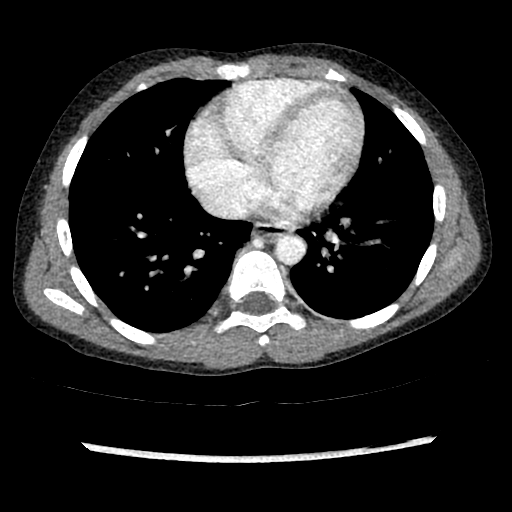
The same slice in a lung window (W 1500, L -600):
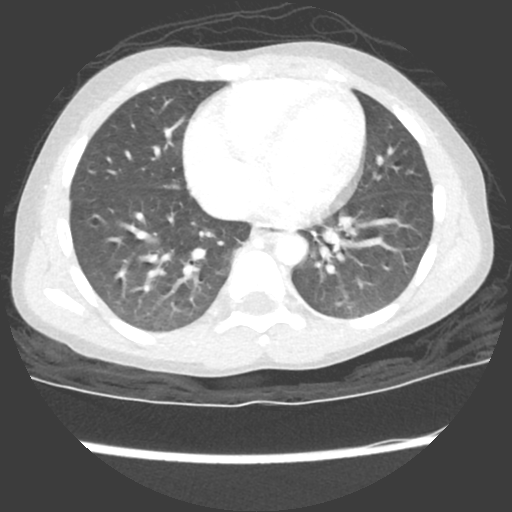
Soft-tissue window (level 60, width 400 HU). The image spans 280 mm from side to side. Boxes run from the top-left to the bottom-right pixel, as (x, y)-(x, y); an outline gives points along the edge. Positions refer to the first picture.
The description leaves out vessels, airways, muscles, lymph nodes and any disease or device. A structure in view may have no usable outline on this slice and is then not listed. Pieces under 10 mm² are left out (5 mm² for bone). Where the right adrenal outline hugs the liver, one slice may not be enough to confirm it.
CT, axial slice, boy aged 9, IV contrast given.
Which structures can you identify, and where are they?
Right lung: outline (177, 78) (199, 82) (222, 80) (226, 84) (204, 99) (187, 122) (181, 143) (183, 175) (189, 194) (207, 214) (220, 220) (246, 222) (250, 229) (249, 236) (240, 241) (232, 252) (227, 278) (203, 314) (181, 327) (150, 331) (121, 319) (84, 274) (70, 230) (70, 185) (89, 140) (102, 123) (129, 98) with a hole (181, 119) (182, 121) (172, 130) (171, 136) (167, 138) (163, 130) with a hole (126, 223) (146, 231) (153, 239) (136, 238) (124, 225) with a hole (197, 247) (204, 249) (206, 255) (194, 262) (191, 252) with a hole (149, 253) (159, 256) (169, 253) (170, 258) (161, 266) (165, 273) (156, 276) (145, 292) (140, 288) (147, 273) (156, 266) (141, 259) with a hole (187, 262) (200, 268) (196, 273) (198, 283) (194, 284) (191, 278) (175, 288)
Heart: outline (260, 78) (313, 79) (333, 83) (354, 96) (363, 115) (364, 135) (355, 172) (331, 205) (306, 223) (217, 217) (200, 204) (186, 178) (183, 146) (193, 116) (226, 88)
Spinal canal: outline (253, 291) (261, 291) (265, 293) (268, 297) (269, 307) (265, 312) (259, 315) (252, 315) (245, 312) (242, 306) (245, 296)
Esophagus: outline (257, 223) (284, 224) (290, 228) (290, 231) (276, 243) (270, 243) (252, 235) (252, 230)
Left lung: outline (354, 90) (383, 105) (419, 145) (433, 188) (433, 227) (413, 276) (392, 301) (358, 317) (335, 317) (311, 307) (294, 286) (291, 274) (308, 254) (308, 241) (300, 231) (322, 224) (343, 206) (361, 173) (366, 120) with a hole (341, 215) (352, 217) (356, 229) (354, 236) (341, 230) (339, 234) (343, 239) (361, 241) (380, 237) (391, 248) (379, 244) (341, 248) (339, 251) (344, 259) (338, 260) (321, 234) (326, 225) (337, 227) with a hole (385, 217) (397, 221) (369, 224) (374, 219) with a hole (321, 244) (333, 255) (331, 259) (336, 269) (333, 274) (325, 270) (319, 253)
Bones: outline (47, 288) (57, 289) (63, 292) (83, 307) (82, 312) (79, 314) (54, 303) (44, 293) (44, 290); outline (61, 219) (63, 219) (67, 223) (71, 237) (71, 249) (68, 255) (64, 253) (57, 237) (56, 227) (58, 221); outline (84, 136) (86, 139) (83, 150) (79, 156) (68, 184) (65, 185) (62, 181) (62, 174) (66, 158) (77, 141); outline (72, 267) (77, 268) (84, 276) (91, 288) (97, 305) (93, 305) (90, 303) (77, 288) (70, 273); outline (113, 319) (119, 320) (136, 329) (145, 332) (150, 335) (154, 339) (154, 341) (152, 343) (142, 344) (127, 338) (112, 325) (111, 320); (138, 83)-(145, 89); outline (281, 306) (283, 306) (289, 312) (293, 312) (299, 316) (304, 322) (303, 327) (296, 329) (288, 323) (280, 321) (271, 325) (262, 332) (259, 332) (249, 326) (241, 324) (230, 326) (219, 332) (216, 329) (231, 315) (232, 312) (238, 311) (243, 314) (260, 316) (270, 314); outline (225, 65) (246, 65) (248, 67) (248, 73) (243, 77) (238, 75) (234, 78) (228, 79) (222, 76) (217, 71) (218, 68); outline (255, 250) (267, 254) (274, 261) (284, 288) (281, 301) (278, 301) (270, 293) (262, 290) (250, 291) (237, 301) (231, 296) (229, 287) (237, 261) (245, 253); (258, 335)-(269, 345); (325, 69)-(344, 81); outline (393, 304) (396, 304) (398, 306) (397, 309) (390, 317) (382, 323) (368, 328) (356, 328) (350, 323) (352, 320) (362, 318); outline (396, 107) (407, 112) (415, 120) (424, 134) (425, 143) (421, 143) (401, 121) (394, 111); outline (432, 244) (434, 244) (436, 247) (436, 255) (433, 263) (425, 277) (418, 284) (416, 284) (415, 280) (420, 262) (424, 254); outline (438, 185) (443, 188) (446, 198) (445, 212) (441, 220) (438, 220) (436, 218) (433, 207) (434, 190) (435, 187)
Skin surface: outline (302, 42) (341, 46) (383, 62) (417, 88) (465, 143) (481, 174) (492, 243) (489, 266) (475, 290) (454, 309) (428, 325) (347, 359) (318, 367) (270, 367) (225, 375) (159, 371) (92, 357) (29, 323) (20, 312) (13, 293) (18, 211) (28, 179) (50, 133) (78, 92) (111, 65) (150, 50) (192, 48) (237, 52)